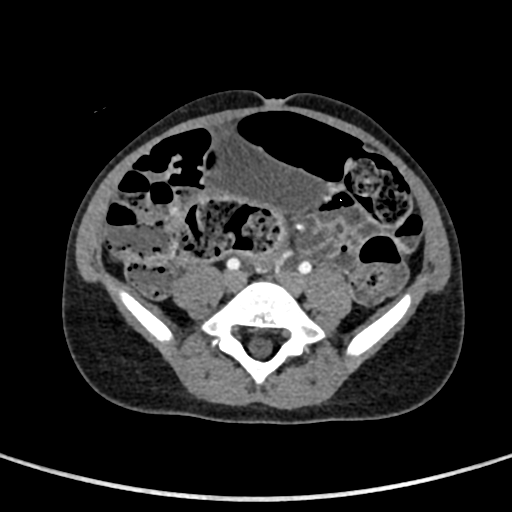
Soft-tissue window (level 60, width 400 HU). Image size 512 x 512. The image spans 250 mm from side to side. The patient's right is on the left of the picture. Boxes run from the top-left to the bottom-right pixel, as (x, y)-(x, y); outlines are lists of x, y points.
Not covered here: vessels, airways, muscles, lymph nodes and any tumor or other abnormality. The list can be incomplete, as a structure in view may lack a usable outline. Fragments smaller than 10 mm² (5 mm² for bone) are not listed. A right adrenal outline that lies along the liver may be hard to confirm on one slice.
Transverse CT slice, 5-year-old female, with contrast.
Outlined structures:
[{"structure": "large intestine", "location": ["outline (127, 169) (137, 170) (153, 181) (165, 180) (174, 190) (180, 215) (189, 204) (206, 197) (237, 200) (274, 210) (283, 217) (287, 226) (287, 240) (282, 251) (268, 265) (234, 253) (213, 261) (194, 261) (184, 256) (174, 242) (173, 255) (180, 266) (177, 282) (166, 298) (160, 301) (148, 298) (125, 279) (123, 265) (106, 251) (103, 244) (106, 209)", "(204, 149)-(218, 172)", "outline (272, 109) (306, 114) (359, 137) (367, 148) (385, 154) (409, 183) (412, 207) (406, 217) (395, 226) (375, 222) (343, 187) (271, 157) (235, 130) (234, 125) (240, 117)", "outline (376, 234) (386, 234) (394, 240) (407, 264) (409, 275) (396, 294) (387, 296) (376, 305) (366, 305) (352, 297) (349, 280) (358, 265) (357, 256) (360, 246) (367, 238)"]},
{"structure": "small intestine", "location": ["outline (197, 126) (208, 128) (212, 137) (202, 166) (209, 192) (190, 201) (180, 210) (177, 193) (168, 180) (163, 177) (154, 179) (131, 164) (158, 140)", "outline (338, 189) (345, 191) (361, 211) (381, 227) (395, 228) (411, 214) (418, 213) (423, 220) (423, 229) (415, 249) (404, 257) (390, 233) (377, 232) (368, 235) (360, 243) (355, 264) (347, 271) (331, 265) (317, 265) (300, 256) (295, 239) (304, 227) (295, 222) (292, 215) (310, 210)"]},
{"structure": "urinary bladder", "location": ["outline (222, 131) (234, 133) (272, 160) (321, 181) (325, 186) (322, 196) (309, 208) (291, 212) (212, 190) (208, 185) (207, 175) (218, 164) (219, 155) (214, 141)"]},
{"structure": "skeleton", "location": ["outline (121, 292) (125, 292) (156, 317) (169, 330) (171, 334) (170, 338) (167, 340) (160, 340) (151, 333) (125, 305) (120, 295)", "outline (258, 282) (268, 282) (283, 288) (324, 333) (320, 339) (306, 343) (301, 353) (288, 355) (259, 383) (236, 358) (219, 347) (220, 339) (217, 335) (202, 327) (241, 291) with a hole (233, 324) (284, 327) (291, 332) (291, 337) (271, 360) (259, 362) (249, 357) (240, 343) (231, 336) (229, 331)", "outline (406, 295) (409, 296) (410, 302) (407, 309) (397, 322) (376, 342) (361, 353) (357, 355) (348, 353) (348, 347) (352, 340) (360, 332) (390, 310)"]},
{"structure": "outer skin contour", "location": ["outline (226, 90) (247, 90) (272, 99) (318, 94) (344, 102) (380, 125) (434, 185) (450, 216) (459, 245) (464, 331) (459, 356) (450, 376) (439, 391) (422, 405) (400, 415) (376, 420) (306, 424) (230, 423) (125, 409) (96, 392) (78, 370) (63, 329) (62, 287) (68, 237) (84, 196) (105, 166) (155, 123) (188, 102)"]}]